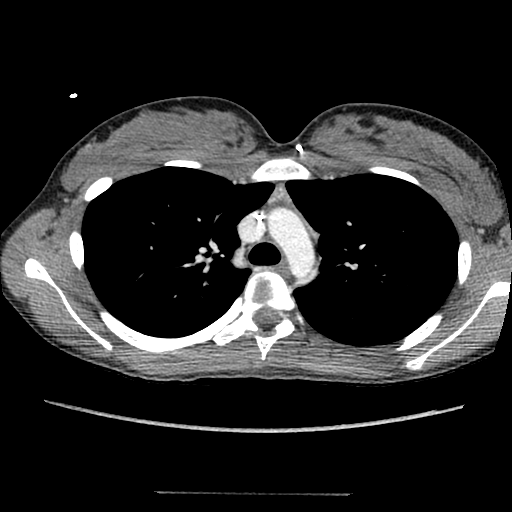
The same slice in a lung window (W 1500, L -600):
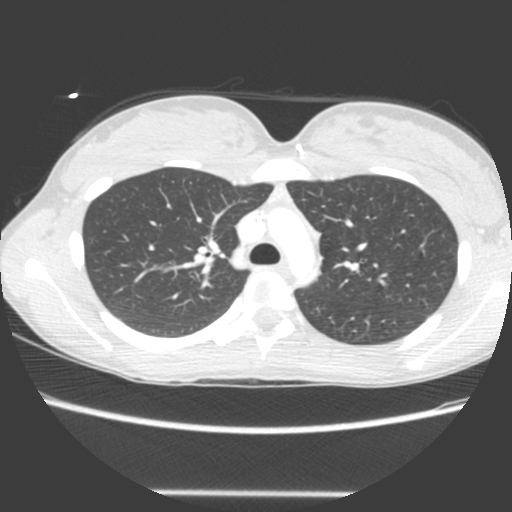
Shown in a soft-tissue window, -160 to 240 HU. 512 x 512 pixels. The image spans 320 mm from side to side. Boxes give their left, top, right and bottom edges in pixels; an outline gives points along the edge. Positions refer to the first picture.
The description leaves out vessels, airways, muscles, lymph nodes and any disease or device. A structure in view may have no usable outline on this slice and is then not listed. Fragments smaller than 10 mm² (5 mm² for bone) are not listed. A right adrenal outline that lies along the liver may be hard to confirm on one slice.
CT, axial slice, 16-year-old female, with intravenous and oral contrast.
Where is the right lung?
Outline (169, 167) (206, 172) (233, 186) (261, 182) (271, 186) (267, 198) (235, 224) (239, 244) (228, 261) (236, 270) (248, 271) (243, 288) (216, 319) (192, 333) (176, 337) (139, 331) (108, 309) (96, 294) (86, 271) (82, 237) (84, 216) (93, 200) (117, 182) with a hole (222, 210) (224, 212) (212, 225) (213, 215) with a hole (210, 235) (226, 256) (214, 258) (208, 273) (208, 286) (201, 287) (205, 276) (200, 265) (168, 269) (172, 265) (192, 261) (197, 248) (204, 245) (207, 242) (205, 237).
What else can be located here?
- Spinal canal: left=255, top=308, right=278, bottom=327
- Left lung: outline (359, 174) (389, 176) (416, 186) (439, 205) (457, 235) (457, 270) (441, 304) (406, 335) (371, 345) (354, 345) (333, 339) (314, 327) (300, 310) (294, 291) (314, 282) (322, 272) (321, 234) (296, 206) (286, 186) (293, 180) (328, 182) with a hole (343, 261) (356, 261) (360, 265) (358, 271) (352, 272) (344, 266) (334, 267)
- Esophagus: left=277, top=263, right=290, bottom=277
- Right breast: outline (186, 97) (218, 98) (244, 108) (262, 127) (263, 145) (252, 154) (241, 157) (179, 148) (133, 151) (104, 163) (73, 191) (57, 183) (56, 173) (65, 156) (108, 120) (145, 104)
- Left breast: outline (355, 103) (406, 108) (439, 120) (466, 136) (491, 160) (499, 173) (506, 196) (503, 219) (492, 227) (474, 224) (454, 182) (423, 163) (389, 156) (327, 155) (306, 145) (304, 132) (316, 117) (336, 106)
- Skeleton: outline (30, 258) (36, 260) (45, 269) (54, 284) (61, 291) (75, 314) (94, 333) (108, 342) (111, 346) (111, 349) (106, 348) (75, 320) (67, 310) (58, 291) (52, 285) (45, 280) (31, 278) (26, 275) (25, 263); left=69, top=232, right=83, bottom=267; outline (103, 177) (108, 177) (111, 179) (110, 185) (95, 197) (89, 200) (85, 199) (85, 193) (88, 188) (94, 182); outline (265, 271) (277, 274) (290, 288) (289, 296) (293, 306) (290, 309) (259, 307) (251, 316) (257, 329) (255, 331) (246, 329) (241, 335) (222, 345) (210, 338) (174, 350) (151, 352) (138, 348) (115, 334) (101, 316) (103, 312) (107, 313) (128, 328) (146, 336) (162, 339) (184, 338) (219, 319) (238, 298) (241, 298) (243, 303) (250, 279); left=165, top=160, right=199, bottom=167; left=252, top=159, right=308, bottom=181; outline (285, 319) (291, 322) (294, 328) (293, 330) (286, 336) (278, 338) (270, 346) (270, 348) (266, 352) (265, 357) (262, 359) (262, 353) (258, 346) (256, 336) (260, 336) (263, 338) (274, 335) (276, 333) (275, 327); outline (375, 167) (386, 167) (399, 170) (412, 176) (417, 181) (417, 183) (401, 177) (384, 173) (377, 173) (371, 169); outline (436, 315) (441, 317) (440, 320) (429, 335) (411, 347) (401, 350) (398, 349) (410, 334) (431, 317); outline (498, 281) (508, 282) (509, 290) (506, 295) (494, 296) (487, 300) (476, 316) (453, 339) (434, 350) (423, 361) (419, 368) (412, 368) (407, 365) (409, 361) (414, 360) (426, 353) (458, 330) (473, 315) (490, 287); left=458, top=242, right=471, bottom=283
- Outer skin contour: outline (182, 96) (229, 100) (247, 110) (272, 137) (282, 141) (296, 136) (326, 110) (354, 102) (385, 103) (417, 110) (447, 122) (468, 136) (497, 167) (510, 213) (510, 299) (497, 339) (488, 355) (444, 375) (376, 387) (246, 377) (157, 383) (107, 371) (62, 351) (43, 338) (1, 292) (1, 231) (39, 193) (64, 154) (95, 127) (130, 108)